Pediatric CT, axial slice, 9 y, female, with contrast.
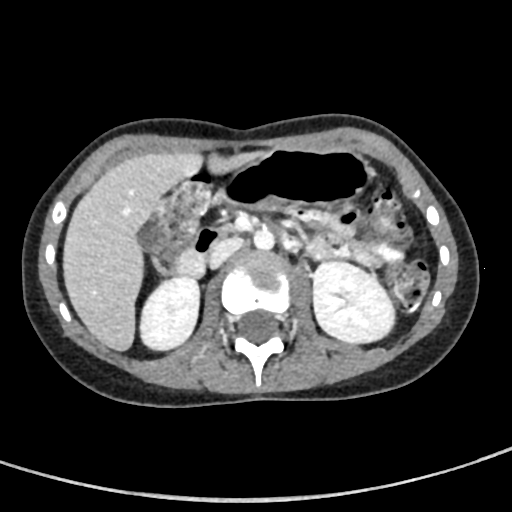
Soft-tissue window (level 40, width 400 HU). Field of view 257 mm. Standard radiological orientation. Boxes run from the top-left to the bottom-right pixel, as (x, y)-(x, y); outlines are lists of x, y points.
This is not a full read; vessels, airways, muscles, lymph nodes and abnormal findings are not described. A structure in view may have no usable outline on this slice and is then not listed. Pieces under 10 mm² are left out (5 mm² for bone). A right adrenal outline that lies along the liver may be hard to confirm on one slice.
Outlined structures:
Vertebral canal: (237, 309)-(278, 344)
Liver: outline (176, 152) (198, 153) (202, 163) (196, 172) (161, 196) (135, 235) (144, 265) (141, 285) (133, 304) (133, 336) (126, 349) (115, 350) (94, 336) (70, 299) (64, 275) (67, 233) (81, 199) (115, 166) (136, 156); outline (254, 151) (262, 151) (262, 153) (232, 171) (221, 174) (214, 174) (208, 170) (206, 165) (206, 158) (211, 152) (216, 152) (221, 157) (225, 158) (232, 154); area 36.5 cm²
Gallbladder: (137, 224)-(162, 249); area 1.2 cm²
Stomach: outline (281, 147) (355, 152) (367, 165) (368, 181) (356, 196) (336, 204) (284, 200) (265, 200) (250, 205) (229, 203) (222, 191) (224, 181) (270, 150); area 17.2 cm²
Duodenum: outline (205, 226) (223, 230) (228, 234) (228, 236) (214, 245) (204, 274) (198, 279) (187, 275) (173, 275) (172, 263) (174, 258) (181, 250) (186, 248) (191, 243) (200, 228); (275, 227)-(303, 250); area 4.9 cm²
Small bowel: outline (262, 202) (294, 204) (326, 210) (353, 202) (360, 209) (357, 223) (358, 238) (363, 242) (385, 242) (404, 254) (405, 258) (392, 259) (378, 270) (340, 258) (313, 261) (306, 249) (309, 226) (304, 221) (284, 213) (247, 207); area 10.9 cm²
Large bowel: outline (201, 171) (206, 171) (215, 183) (208, 209) (201, 217) (199, 227) (191, 241) (174, 255) (170, 264) (171, 274) (163, 275) (155, 268) (149, 252) (162, 240) (164, 233) (156, 223) (150, 222) (150, 218) (162, 197) (171, 188); (358, 184)-(414, 251); (382, 258)-(430, 313); area 20.6 cm²
Right kidney: outline (177, 277) (189, 277) (198, 283) (199, 307) (194, 328) (187, 339) (174, 348) (150, 349) (140, 337) (142, 308) (150, 294) (160, 284); area 8.8 cm²
Left kidney: outline (331, 260) (340, 260) (362, 269) (385, 290) (395, 313) (393, 326) (385, 336) (368, 343) (354, 343) (328, 334) (319, 325) (313, 307) (313, 278) (317, 266); area 13.5 cm²
Bone: (46, 246)-(53, 262); (52, 203)-(65, 222); (60, 305)-(69, 319); (222, 269)-(288, 315); outline (239, 338) (243, 338) (256, 346) (259, 346) (272, 338) (278, 338) (282, 343) (282, 349) (279, 352) (270, 354) (265, 360) (261, 369) (258, 382) (249, 358) (245, 354) (236, 349) (236, 340); (427, 207)-(438, 224); (433, 293)-(440, 304); (440, 247)-(449, 263)
Body surface (skin): outline (327, 113) (360, 116) (392, 131) (438, 178) (467, 223) (479, 267) (477, 299) (460, 337) (433, 368) (401, 387) (349, 399) (149, 407) (105, 397) (78, 382) (56, 362) (38, 337) (26, 312) (22, 291) (22, 247) (28, 222) (39, 199) (83, 148) (116, 126) (148, 118) (191, 118) (232, 127) (251, 127)